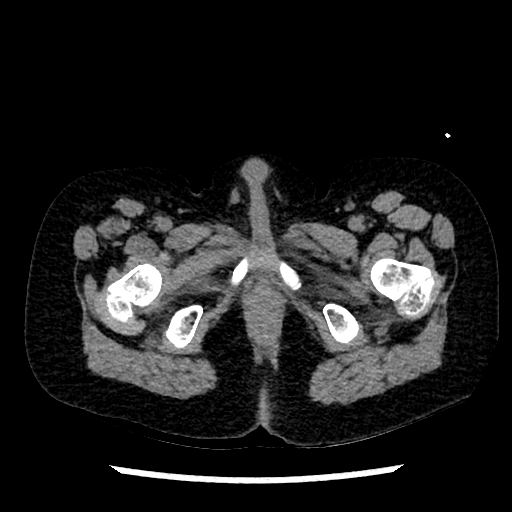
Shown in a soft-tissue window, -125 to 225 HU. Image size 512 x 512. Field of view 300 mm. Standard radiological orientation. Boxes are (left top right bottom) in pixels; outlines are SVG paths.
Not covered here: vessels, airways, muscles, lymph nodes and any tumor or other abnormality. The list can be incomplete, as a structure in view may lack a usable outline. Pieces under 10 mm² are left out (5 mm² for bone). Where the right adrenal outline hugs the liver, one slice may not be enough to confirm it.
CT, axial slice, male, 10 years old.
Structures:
| Structure | Location |
|---|---|
| Rectum | (252 306 274 339) |
| Right proximal femur | (106 264 161 322) |
| Left proximal femur | (371 259 433 314) |
| Other bones | (166 306 201 347); (232 261 247 282); (280 264 298 288); (324 304 357 342); (408 311 423 318) |
| Skin surface | outline M249 154H270L282 158L319 186L326 184L339 169L357 160L391 156L418 158L445 168L467 187L485 216L495 246L499 322L485 367L462 401L419 421L360 441L299 447L263 431L231 440L176 437L66 405L41 386L26 353L24 311L34 243L42 220L56 196L86 174L127 167L171 170L193 185L202 186L222 165Z |